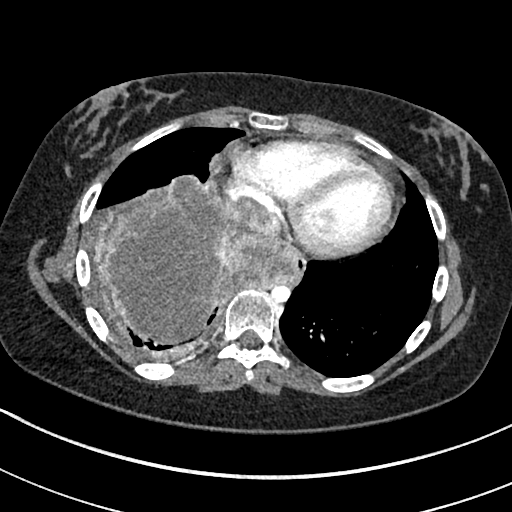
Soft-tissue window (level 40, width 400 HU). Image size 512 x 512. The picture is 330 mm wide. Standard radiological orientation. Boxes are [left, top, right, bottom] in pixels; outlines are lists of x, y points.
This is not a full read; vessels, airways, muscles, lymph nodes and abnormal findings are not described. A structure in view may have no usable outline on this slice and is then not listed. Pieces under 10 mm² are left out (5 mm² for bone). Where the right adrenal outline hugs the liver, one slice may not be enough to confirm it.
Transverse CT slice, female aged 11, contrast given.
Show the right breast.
Outline 156,77 193,80 202,84 208,95 201,102 124,140 84,180 71,183 60,179 52,167 50,145 66,117 96,94.
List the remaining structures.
- Right lung: outline 187,128 233,128 241,131 241,134 229,140 209,158 207,175 203,179 194,173 182,173 175,175 164,185 149,187 128,199 103,207 98,205 104,186 129,156 164,136
- Heart: outline 278,134 305,134 340,140 359,146 392,165 403,182 404,199 388,231 372,245 352,255 315,259 301,254 283,240 262,204 254,200 224,198 218,192 214,175 220,154 236,142
- Spinal canal: [240, 330, 260, 347]
- Left lung: outline 408,181 414,184 425,202 437,240 437,269 425,315 399,350 376,368 350,377 326,375 301,360 285,342 280,331 280,318 286,303 302,280 309,262 341,262 380,243 394,227 406,202
- Esophagus: [294, 257, 305, 271]
- Left breast: outline 419,114 436,115 461,128 493,164 499,181 497,201 488,221 474,235 457,223 430,180 389,137 388,132 395,123
- Bones: [76, 250, 90, 285]; outline 96,184 100,184 101,188 89,217 82,222 80,221 79,216 82,200 87,191; outline 89,307 94,309 100,315 107,327 108,332 105,337 105,340 99,338 88,321 86,309; outline 172,125 174,127 177,127 145,145 133,149 133,147 146,136 161,128; [135, 363, 173, 379]; outline 244,290 264,292 271,298 274,322 271,339 266,344 278,357 283,357 288,362 287,366 265,359 247,368 233,357 218,357 218,354 231,344 234,344 239,350 256,351 266,344 251,328 244,330 233,339 226,339 226,311 234,298; [246, 370, 252, 379]; [250, 112, 287, 129]; [323, 375, 373, 392]; outline 360,135 380,145 389,153 391,157 385,157 361,143 355,138 356,136; outline 425,321 428,322 430,325 427,333 419,344 413,350 408,352 406,349 406,343 409,337 416,328; outline 427,199 430,199 435,202 443,214 445,221 445,234 443,238 440,238 434,229 432,219 426,203; [432, 266, 448, 300]
- Skin surface: outline 180,72 255,72 373,90 431,110 458,125 477,142 495,165 510,195 511,309 483,371 462,394 433,409 366,427 292,435 225,433 159,423 98,405 34,377 1,348 1,216 38,147 66,113 93,94 130,80